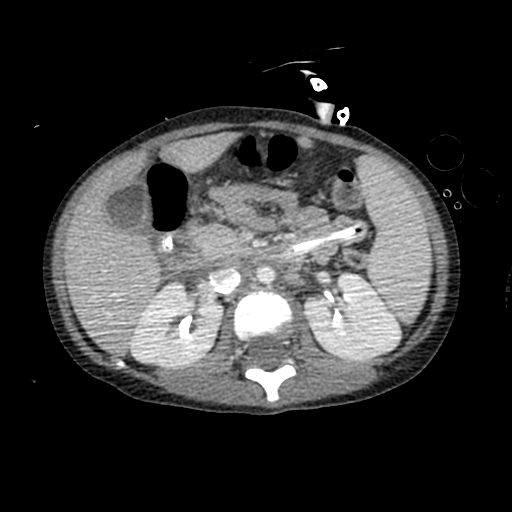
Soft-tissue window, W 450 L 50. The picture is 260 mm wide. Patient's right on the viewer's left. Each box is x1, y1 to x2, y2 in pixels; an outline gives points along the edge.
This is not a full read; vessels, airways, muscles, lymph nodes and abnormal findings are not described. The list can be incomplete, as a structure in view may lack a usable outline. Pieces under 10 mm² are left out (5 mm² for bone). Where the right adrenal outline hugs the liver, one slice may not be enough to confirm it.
Pediatric CT, axial slice, female, 5 years old, IV contrast given.
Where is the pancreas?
At x1=189 y1=223 x2=241 y2=260.
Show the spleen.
Outline [361, 155, 380, 158, 403, 176, 415, 195, 425, 223, 431, 256, 429, 286, 417, 316, 408, 324, 397, 316, 368, 276, 376, 235, 358, 169].
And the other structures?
- Liver: outline [139, 151, 144, 151, 145, 156, 138, 171, 106, 194, 101, 203, 101, 214, 112, 231, 146, 239, 157, 262, 158, 281, 131, 326, 123, 354, 117, 356, 100, 346, 78, 319, 68, 292, 63, 248, 70, 220, 90, 186, 110, 166]; outline [225, 132, 234, 132, 235, 135, 221, 148, 209, 163, 198, 169, 186, 169, 164, 158, 160, 154, 160, 149, 170, 142]
- Gallbladder: x1=104 y1=181 x2=146 y2=232
- Right kidney: outline [178, 282, 186, 287, 187, 304, 185, 310, 171, 323, 171, 337, 189, 337, 196, 324, 200, 300, 213, 298, 223, 306, 221, 322, 213, 344, 201, 358, 185, 365, 155, 366, 141, 363, 130, 352, 130, 342, 136, 326, 153, 297, 164, 286]
- Large intestine: outline [254, 134, 291, 136, 299, 147, 297, 160, 291, 167, 281, 171, 255, 168, 218, 181, 191, 198, 187, 220, 180, 229, 152, 232, 145, 180, 145, 172, 151, 163, 168, 162, 186, 174, 194, 175, 213, 166, 238, 140]; x1=331 y1=166 x2=362 y2=212; x1=342 y1=248 x2=366 y2=269
- Duodenum: x1=159 y1=234 x2=174 y2=252
- Small intestine: outline [232, 184, 294, 191, 299, 196, 300, 207, 313, 205, 323, 208, 330, 220, 343, 214, 364, 221, 368, 227, 366, 237, 362, 242, 341, 245, 325, 265, 308, 256, 299, 274, 302, 283, 288, 283, 282, 267, 269, 262, 250, 261, 240, 255, 247, 250, 293, 240, 297, 232, 293, 229, 257, 231, 231, 221, 208, 191]
- Spinal canal: x1=250 y1=339 x2=281 y2=368
- Left kidney: outline [343, 272, 357, 274, 365, 280, 397, 322, 401, 340, 390, 352, 368, 360, 349, 360, 333, 354, 316, 339, 306, 318, 304, 302, 313, 295, 323, 296, 330, 312, 341, 317, 345, 304, 337, 277]
- Bones: x1=234 y1=291 x2=291 y2=338; outline [285, 365, 292, 366, 295, 370, 295, 373, 292, 376, 286, 378, 279, 385, 277, 388, 278, 398, 273, 401, 268, 400, 267, 393, 259, 382, 250, 379, 245, 375, 246, 371, 250, 368, 261, 369, 265, 372, 274, 372]
- Skin surface: outline [212, 106, 299, 110, 311, 113, 323, 127, 353, 124, 410, 160, 439, 191, 451, 213, 457, 237, 461, 270, 459, 298, 443, 342, 414, 377, 384, 393, 342, 405, 269, 415, 214, 413, 131, 397, 85, 371, 64, 348, 50, 318, 42, 279, 46, 234, 64, 195, 89, 166, 125, 140, 173, 116]